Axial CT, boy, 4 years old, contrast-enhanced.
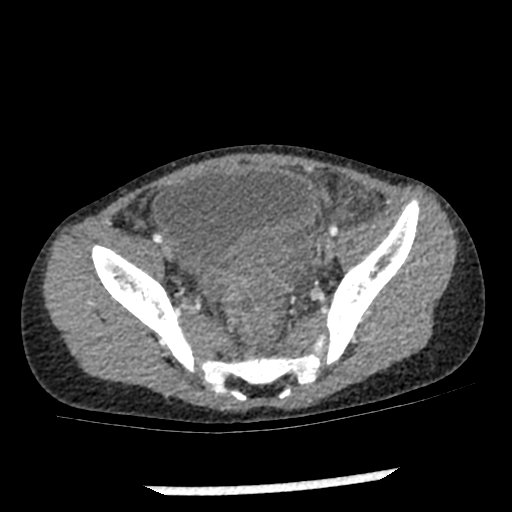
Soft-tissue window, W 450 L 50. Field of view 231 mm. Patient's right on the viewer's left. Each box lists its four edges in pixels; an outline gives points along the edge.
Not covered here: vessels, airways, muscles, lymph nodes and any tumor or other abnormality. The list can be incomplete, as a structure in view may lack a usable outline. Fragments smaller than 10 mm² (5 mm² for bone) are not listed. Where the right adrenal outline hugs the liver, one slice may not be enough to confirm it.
Anatomy:
Large intestine: outline (311, 212) (320, 213) (326, 225) (311, 240) (307, 257) (291, 286) (285, 311) (280, 315) (255, 313) (234, 326) (229, 323) (222, 310) (222, 281) (230, 260) (260, 237) (296, 226)
Urinary bladder: outline (248, 167) (286, 171) (310, 183) (313, 199) (305, 216) (294, 224) (236, 242) (202, 262) (178, 256) (166, 243) (156, 224) (154, 203) (159, 194) (198, 176)
Rectum: left=239, top=314, right=283, bottom=349
Bones: outline (96, 245) (110, 249) (146, 273) (163, 288) (171, 306) (179, 312) (178, 326) (192, 352) (192, 371) (177, 359) (166, 344) (160, 342) (161, 336) (157, 332) (113, 298) (104, 287) (92, 258) (92, 249); outline (311, 354) (319, 359) (319, 365) (314, 373) (315, 378) (307, 383) (301, 383) (298, 379) (298, 374) (291, 369) (271, 381) (263, 383) (253, 383) (239, 375) (228, 372) (222, 375) (222, 386) (225, 391) (217, 392) (214, 386) (206, 380) (206, 374) (202, 368) (202, 365) (208, 361) (231, 364) (255, 359) (259, 361) (263, 358) (296, 359); left=234, top=393, right=243, bottom=398; left=280, top=391, right=287, bottom=397; outline (413, 200) (417, 202) (419, 210) (416, 231) (407, 257) (362, 314) (342, 353) (334, 361) (327, 363) (330, 343) (327, 317) (338, 286) (345, 275) (388, 236) (405, 207)
Skin surface: outline (253, 144) (299, 146) (351, 158) (415, 179) (437, 192) (453, 208) (474, 244) (484, 287) (483, 322) (478, 339) (466, 359) (444, 378) (391, 399) (320, 415) (253, 424) (203, 425) (95, 413) (71, 407) (48, 393) (34, 376) (26, 358) (21, 307) (29, 272) (52, 232) (77, 210) (159, 166) (207, 150)